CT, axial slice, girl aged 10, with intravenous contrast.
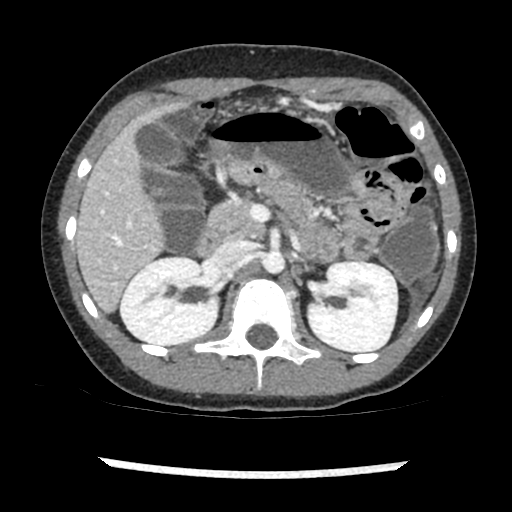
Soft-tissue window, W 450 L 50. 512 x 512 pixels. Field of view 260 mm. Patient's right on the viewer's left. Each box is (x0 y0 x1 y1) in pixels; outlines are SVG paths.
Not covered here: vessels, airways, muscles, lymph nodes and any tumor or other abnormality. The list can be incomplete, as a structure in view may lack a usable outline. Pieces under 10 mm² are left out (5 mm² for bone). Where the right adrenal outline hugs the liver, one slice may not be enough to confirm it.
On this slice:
- Spinal canal: outline M258 324H263L270 327L274 331L276 336L274 342L265 349L255 347L249 342L247 338V335L251 328Z
- Liver: outline M181 101L189 102V105L149 119L133 133L143 187L157 210L164 243L157 254L129 277L115 309L106 313L90 293L77 258V225L84 192L98 160L127 124L144 112Z
- Gallbladder: outline M152 121L161 122L173 131L184 153V156L181 159L169 165H155L146 162L140 157L136 149L135 136L141 126Z
- Pancreas: outline M242 202L249 203V217L253 221L260 222L264 226L265 232L261 237L250 235L228 241L224 240L222 230L218 227L208 224V216L211 210L216 206L226 203Z
- Duodenum: outline M208 227L219 230L222 234V239L209 255L199 257L195 253L196 243L204 229Z; outline M301 232H310L314 236L317 252V256L315 259H311L305 255L304 250L298 240V234Z
- Small intestine: outline M256 112L282 113L309 122L324 132L341 154L356 166H376L416 156L423 167V178L429 192L409 207L397 225L379 237L370 257L352 259L343 252V205L333 197L307 191L304 195L310 208L307 214L310 222L319 216L331 222L339 244V256L321 264L316 235L310 229L299 226L265 195L258 184L236 183L226 166L212 156L210 133L226 120Z
- Large intestine: outline M142 165L189 174L198 180L203 222L193 242L191 254L167 249L164 221L146 186Z; outline M208 98H215L217 100L216 109L213 116L204 127L198 138L192 144L184 142L180 138L176 130L168 122L160 119L189 110L194 106L196 101Z; outline M348 103L370 104L389 113L409 134L417 150L403 157L373 164L354 162L350 157L347 139L334 128L332 120L333 112Z; outline M423 203L430 204L433 209L439 257L436 266L426 277L411 286H406L397 279L392 268L380 260V252L386 236L404 221L412 207Z
- Right kidney: outline M168 257L192 260L199 265L201 273L173 279L163 289L162 296L197 305L216 295L218 311L213 326L202 335L183 343L157 345L137 338L128 330L122 320L120 306L130 280L150 263Z
- Left kidney: outline M347 261L379 265L392 274L396 283L397 310L393 329L387 342L372 351L350 352L329 345L314 333L306 314L310 302L326 308L344 309L350 300L362 296L355 289L330 284L326 277L331 265Z
- Bones: (65 216 76 239); (77 159 91 177); (82 294 97 317); (142 344 167 355); outline M256 280L271 281L283 290L290 312L291 332L295 340L300 345L320 353L318 357L306 358L299 364L281 356H266L261 365L259 386L257 362L253 355L228 354L223 357L216 352H197L194 349L198 343L222 340L229 335L237 296L247 282Z with a hole M256 322H266L278 333L276 342L266 350L254 348L245 338L247 329Z; (353 353 378 363); (410 121 424 139); (417 307 432 327); (434 164 445 184); (447 230 456 252)
- Skin surface: outline M210 44L314 46L349 52L379 62L399 74L417 91L456 149L467 174L475 215V265L469 293L457 324L442 349L417 374L395 389L331 409L314 411L222 412L161 405L135 397L108 380L84 353L62 317L48 284L41 245L44 199L62 152L97 101L126 74L160 56Z